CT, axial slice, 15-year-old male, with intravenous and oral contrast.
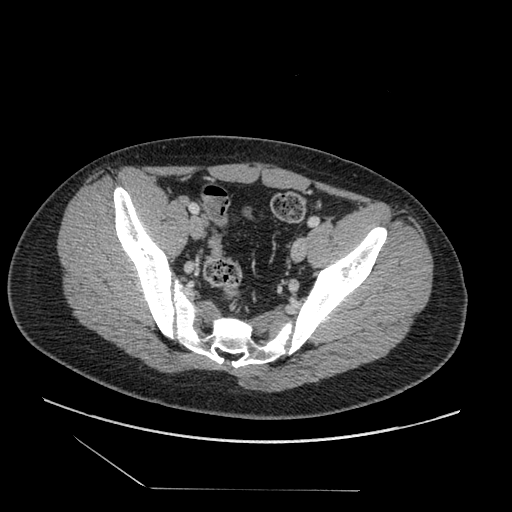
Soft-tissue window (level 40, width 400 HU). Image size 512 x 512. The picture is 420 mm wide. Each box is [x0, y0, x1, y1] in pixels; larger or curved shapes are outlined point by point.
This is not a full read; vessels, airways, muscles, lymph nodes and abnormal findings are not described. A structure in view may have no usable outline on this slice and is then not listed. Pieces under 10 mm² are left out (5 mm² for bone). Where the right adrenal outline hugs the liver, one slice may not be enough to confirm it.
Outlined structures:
- Small intestine: outline 207,183 219,184 225,187 231,197 231,203 228,209 228,222 223,226 211,221 207,217 202,208 200,190; [241, 206, 252, 220]
- Large intestine: outline 213,228 224,235 224,254 228,258 236,260 242,267 243,279 239,287 240,296 238,298 227,300 222,289 212,285 204,277 203,265 210,253 210,251 206,248 206,240; outline 289,190 297,192 306,198 305,212 299,222 287,222 280,219 274,214 270,207 270,202 277,193
- Bones: outline 119,187 127,192 145,232 166,257 171,273 173,337 164,334 153,318 135,265 117,236 113,194; outline 176,281 181,286 180,291 193,307 192,327 198,336 205,336 207,339 214,331 214,321 228,318 250,326 249,339 253,343 265,346 288,323 291,325 291,330 283,345 284,353 272,361 235,367 231,363 240,359 245,354 244,352 232,353 216,346 215,352 223,358 223,361 218,363 187,347 177,333 174,301; outline 375,227 386,231 386,239 366,278 316,326 297,349 288,353 292,346 298,315 314,287 318,274 355,249
- Skin surface: outline 201,135 265,138 328,152 380,174 418,200 448,238 463,273 467,310 463,332 452,355 419,384 377,403 322,417 265,421 195,413 141,401 72,371 30,344 14,321 6,285 18,240 42,203 67,178 101,156 143,142